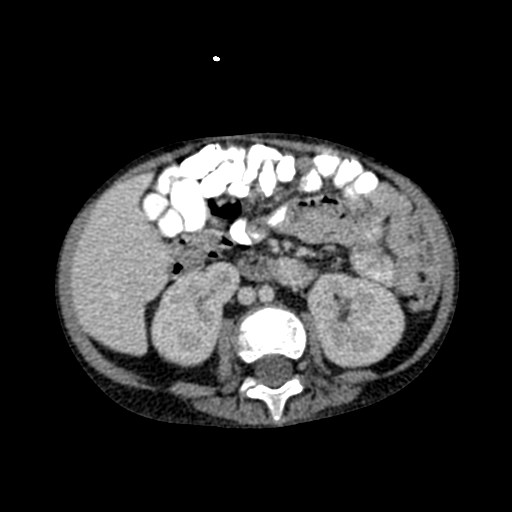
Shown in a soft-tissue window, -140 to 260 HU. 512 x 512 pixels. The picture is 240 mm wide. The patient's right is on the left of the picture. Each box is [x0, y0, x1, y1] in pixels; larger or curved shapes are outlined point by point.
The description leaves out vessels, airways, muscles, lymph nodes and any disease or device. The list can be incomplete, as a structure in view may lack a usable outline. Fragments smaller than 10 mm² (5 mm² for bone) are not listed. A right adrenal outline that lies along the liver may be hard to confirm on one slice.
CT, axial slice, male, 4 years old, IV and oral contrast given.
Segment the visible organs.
Liver: outline 147,172 153,172 153,175 138,205 165,245 167,280 143,309 147,350 136,356 103,346 80,325 72,299 70,272 80,236 101,197 124,180
Small intestine: outline 209,143 262,144 310,157 323,153 352,158 365,165 380,181 386,180 396,186 413,206 409,227 422,256 415,294 397,295 391,287 358,274 348,248 340,243 306,243 294,235 275,231 253,244 243,244 232,237 230,227 238,219 266,214 295,196 301,177 299,174 286,183 278,182 268,198 263,195 257,179 253,180 248,194 242,198 226,190 217,196 205,196 203,225 197,229 182,230 170,238 164,237 158,225 144,215 142,199 162,169 195,154; [271, 256, 319, 289]
Right kidney: outline 216,262 227,262 236,268 239,280 237,290 221,307 221,327 210,356 193,365 178,365 162,357 154,347 152,320 162,294 170,286 181,277 204,271 208,265
Large intestine: outline 224,197 239,198 243,205 242,214 228,227 228,234 236,244 231,249 223,251 222,258 207,258 198,270 185,273 177,279 169,279 166,243 184,232 194,232 204,228 208,218 205,200; outline 416,210 421,212 425,217 433,239 440,271 440,286 430,310 411,311 406,306 406,303 409,301 416,301 419,298 417,292 420,283 425,279 424,274 420,271 420,266 425,262 424,254 420,243 412,230 411,223 412,215
Duodenum: [237, 255, 275, 281]
Left kidney: outline 332,272 364,278 385,287 395,296 403,314 404,327 399,340 386,355 369,365 343,367 330,360 322,350 308,299 318,278
Skeleton: outline 264,308 274,308 289,312 300,322 304,331 305,342 303,350 298,357 293,358 282,353 271,352 264,353 252,361 246,361 240,355 243,350 251,349 247,343 244,346 240,340 240,336 244,333 240,328 242,323 246,318; outline 293,379 296,379 302,388 299,392 291,394 285,399 283,403 282,414 278,419 275,419 271,415 268,405 263,399 258,397 250,397 247,394 247,391 249,389 254,388 258,385 263,385 270,389 276,390 286,382
Outer skin contour: outline 258,132 301,134 349,146 401,172 429,195 451,230 458,256 458,295 449,329 428,365 407,385 380,401 340,415 283,427 242,429 169,423 136,414 116,403 93,382 64,336 54,290 56,263 64,236 86,200 115,172 139,156 183,140